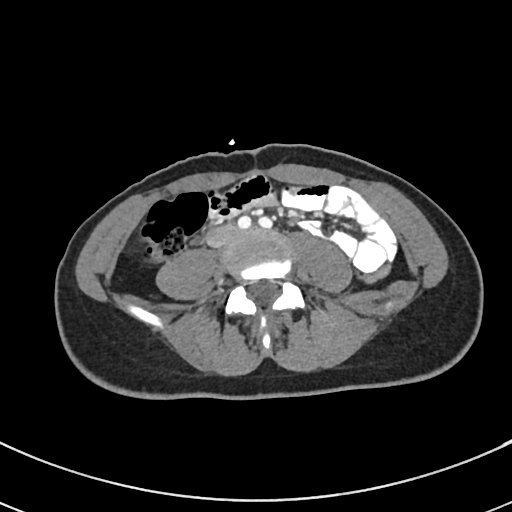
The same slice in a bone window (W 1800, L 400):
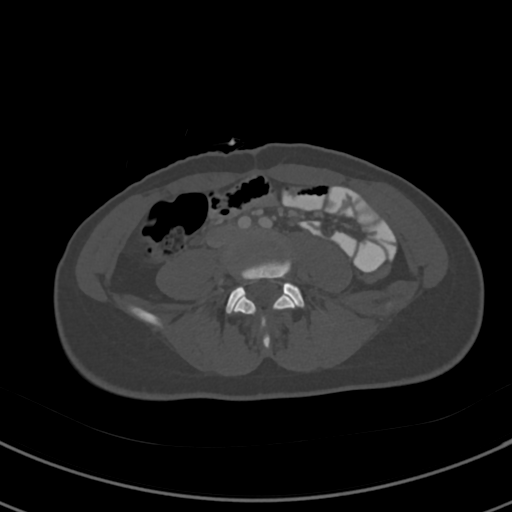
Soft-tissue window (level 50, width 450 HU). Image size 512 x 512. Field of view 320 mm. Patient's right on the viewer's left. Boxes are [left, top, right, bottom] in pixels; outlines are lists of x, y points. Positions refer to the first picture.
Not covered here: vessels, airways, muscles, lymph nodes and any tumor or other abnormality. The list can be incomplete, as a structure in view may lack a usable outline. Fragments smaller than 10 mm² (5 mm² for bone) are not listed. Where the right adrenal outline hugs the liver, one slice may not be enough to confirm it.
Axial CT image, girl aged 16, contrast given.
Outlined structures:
| Organ or tissue | Where |
|---|---|
| Large intestine | outline 188,191 202,191 207,196 208,215 204,225 187,241 186,248 169,261 146,263 143,259 144,245 139,233 140,222 156,201; outline 386,263 390,264 391,271 387,276 377,283 365,283 360,280 355,274 356,271 367,274 374,272 383,264 |
| Small intestine | outline 254,173 294,185 342,185 351,188 392,230 397,241 395,256 372,271 358,269 338,245 296,224 299,220 318,220 328,232 339,230 360,241 365,238 365,233 348,217 338,217 321,210 304,211 276,205 249,209 231,219 210,219 209,199 205,191 |
| Bones | outline 131,307 140,308 154,315 161,325 156,325 140,318 131,311; outline 239,286 241,286 244,289 246,297 253,302 256,308 256,310 252,314 233,311 230,313 226,312 226,305 230,293; outline 286,260 290,262 290,268 283,277 264,277 252,280 245,279 241,275 241,272 243,270 251,266 258,265 264,262 283,262; [263, 334, 269, 347]; outline 285,282 289,282 299,289 304,303 303,307 296,306 294,308 283,309 274,309 272,307 274,302 283,293 282,289 283,284 |
| Skin surface | outline 267,144 318,146 369,162 419,189 453,220 477,258 483,283 481,322 466,353 444,372 422,381 298,397 149,400 113,393 87,379 64,350 54,310 56,272 74,233 113,197 170,164 199,154 245,150 |